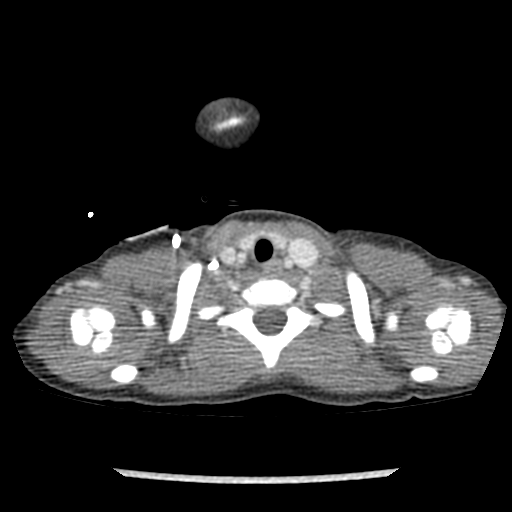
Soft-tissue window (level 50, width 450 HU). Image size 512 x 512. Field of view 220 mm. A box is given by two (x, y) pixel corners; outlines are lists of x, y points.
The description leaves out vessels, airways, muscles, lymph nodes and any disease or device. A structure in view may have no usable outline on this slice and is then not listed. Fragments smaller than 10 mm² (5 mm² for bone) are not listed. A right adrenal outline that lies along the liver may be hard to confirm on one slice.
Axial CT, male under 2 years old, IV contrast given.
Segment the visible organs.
The spinal canal is at (257, 309)-(285, 334). The esophagus is at (263, 259)-(283, 276). Skeleton at (70, 306)-(114, 353); (111, 364)-(137, 382); (142, 309)-(154, 327); outline (194, 263) (198, 263) (201, 265) (199, 281) (193, 295) (186, 327) (181, 336) (172, 342) (168, 338) (176, 312) (178, 282) (184, 270) (189, 265); (198, 306)-(222, 319); outline (292, 306) (312, 316) (314, 318) (312, 321) (315, 322) (306, 326) (280, 350) (277, 360) (271, 367) (266, 366) (261, 352) (236, 329) (228, 325) (223, 326) (217, 323) (220, 318) (248, 307) (254, 312) (251, 317) (256, 329) (266, 336) (274, 336) (283, 329) (288, 320) (286, 311); (242, 281)-(296, 306); (315, 303)-(344, 316); outline (351, 272) (354, 273) (360, 279) (365, 288) (369, 307) (368, 308) (370, 323) (372, 325) (373, 331) (373, 341) (371, 342) (367, 342) (361, 337) (354, 322) (352, 306) (349, 297) (350, 295) (347, 286) (347, 276); (387, 313)-(397, 329); (411, 366)-(437, 381); (426, 306)-(470, 354). The outer skin contour is at outline (247, 209) (286, 212) (329, 228) (396, 235) (480, 274) (499, 296) (503, 317) (493, 350) (479, 379) (462, 395) (440, 401) (333, 406) (287, 396) (267, 396) (221, 405) (151, 406) (79, 400) (47, 385) (28, 368) (17, 344) (18, 325) (35, 302) (62, 276) (136, 234) (161, 227) (197, 226); (199, 99)-(255, 145).